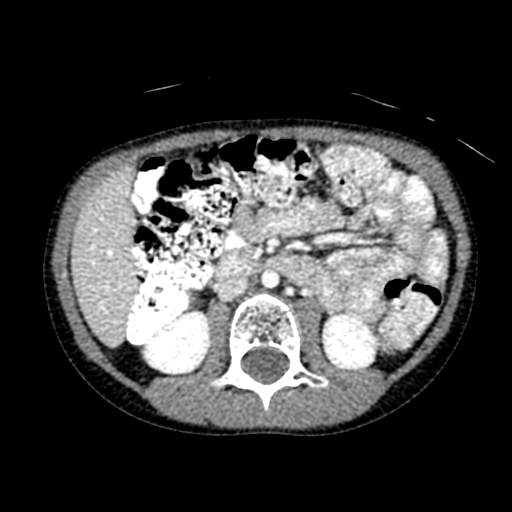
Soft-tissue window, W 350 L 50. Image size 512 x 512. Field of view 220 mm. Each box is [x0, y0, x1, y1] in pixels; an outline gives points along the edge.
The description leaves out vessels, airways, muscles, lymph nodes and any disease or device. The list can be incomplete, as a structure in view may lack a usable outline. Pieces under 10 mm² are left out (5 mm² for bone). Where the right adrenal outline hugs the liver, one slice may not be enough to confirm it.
Axial CT image, male aged 5, with intravenous and oral contrast.
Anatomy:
| Organ or tissue | Where |
|---|---|
| Liver | outline 128,164 133,166 128,188 132,278 122,340 118,345 107,345 95,334 80,309 72,278 72,247 78,217 87,196 99,183 |
| Duodenum | outline 233,249 240,249 249,253 263,265 263,268 252,275 244,277 229,276 219,279 217,281 213,281 212,279 221,263 |
| Small intestine | outline 157,152 164,154 168,158 168,162 163,172 155,182 155,198 152,204 143,213 139,214 132,203 130,195 134,175 139,162 144,157; outline 395,168 417,176 425,184 447,240 448,274 426,279 407,275 386,278 379,286 378,319 374,324 349,312 329,309 314,291 267,266 271,258 286,254 323,258 347,247 388,249 394,243 394,236 380,229 373,219 320,235 277,237 246,247 228,247 234,237 237,212 243,206 289,210 303,196 313,192 325,202 331,199 343,213 349,213 368,201 |
| Large intestine | outline 249,133 299,140 315,157 316,176 300,190 291,206 277,208 239,204 235,208 231,236 211,277 197,291 195,303 140,342 131,341 126,326 136,277 134,218 143,216 153,206 158,195 157,185 172,161; outline 331,142 354,142 384,155 390,161 386,177 364,201 355,206 338,201 330,191 329,176 320,159 320,152; outline 397,278 421,282 442,279 446,282 445,296 435,317 415,344 401,351 386,349 379,339 378,332 382,288 387,282 |
| Right kidney | outline 190,311 199,311 207,319 210,344 200,365 195,370 182,374 163,373 148,365 140,354 148,339 164,325 |
| Left kidney | [322, 314, 376, 369] |
| Skeleton | outline 260,294 274,297 288,307 298,332 299,362 307,372 327,381 324,386 309,386 304,381 295,386 285,385 270,396 267,408 259,394 252,389 240,388 232,383 214,383 231,365 230,336 236,310 243,302 with a hole 260,344 279,347 290,359 289,369 278,381 268,386 256,382 239,366 241,356 252,346 |
| Outer skin contour | outline 275,118 317,118 378,126 411,136 442,158 463,191 477,241 475,294 463,334 444,367 419,394 392,413 348,431 321,436 200,435 165,429 136,419 107,402 84,381 54,332 44,294 43,255 58,196 83,163 121,142 195,122 |